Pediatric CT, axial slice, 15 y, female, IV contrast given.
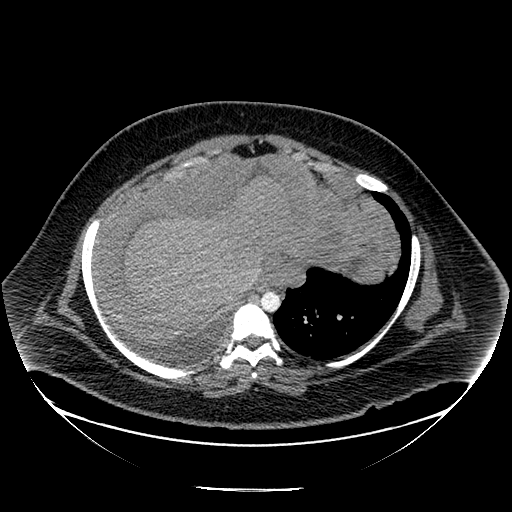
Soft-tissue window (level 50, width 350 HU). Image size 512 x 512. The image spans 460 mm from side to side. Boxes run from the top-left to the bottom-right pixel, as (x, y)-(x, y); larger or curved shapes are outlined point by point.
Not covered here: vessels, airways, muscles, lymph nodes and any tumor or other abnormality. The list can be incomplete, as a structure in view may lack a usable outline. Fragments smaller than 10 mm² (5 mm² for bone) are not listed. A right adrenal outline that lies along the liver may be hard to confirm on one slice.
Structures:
| Structure | Location |
|---|---|
| Liver | outline (256, 175) (270, 176) (285, 188) (292, 205) (293, 223) (270, 254) (254, 284) (197, 323) (177, 323) (142, 310) (123, 278) (125, 253) (136, 230) (161, 216) (199, 219) (215, 216) (225, 210) |
| Spinal canal | (245, 333)-(261, 346) |
| Left lung | outline (377, 193) (393, 201) (410, 230) (410, 264) (398, 302) (380, 328) (348, 352) (335, 357) (299, 353) (281, 337) (273, 317) (283, 304) (287, 291) (300, 288) (307, 282) (309, 270) (319, 268) (359, 286) (377, 286) (399, 268) (403, 254) (401, 233) (391, 213) (375, 198) with a hole (315, 307) (320, 316) (318, 318) (314, 315) with a hole (337, 313) (343, 315) (339, 322) (336, 319) with a hole (303, 315) (308, 316) (309, 324) (302, 323) |
| Skeleton | outline (95, 221) (98, 222) (98, 229) (94, 238) (94, 244) (92, 246) (90, 270) (96, 305) (103, 322) (107, 326) (107, 329) (118, 342) (138, 357) (159, 366) (182, 371) (185, 373) (185, 375) (176, 378) (167, 378) (142, 368) (129, 359) (114, 344) (105, 331) (87, 293) (82, 271) (82, 247) (84, 237) (89, 226); outline (266, 343) (270, 346) (276, 356) (281, 360) (280, 363) (278, 363) (275, 358) (269, 355) (261, 358) (253, 366) (247, 359) (239, 356) (235, 358) (231, 362) (230, 366) (227, 368) (223, 367) (220, 363) (223, 358) (228, 355) (227, 350) (229, 344) (231, 344) (230, 349) (232, 351) (239, 345) (250, 351) (254, 351); outline (247, 304) (253, 304) (257, 306) (265, 314) (270, 324) (273, 337) (278, 344) (278, 349) (275, 348) (273, 345) (273, 341) (271, 338) (265, 337) (263, 335) (251, 333) (240, 340) (232, 337) (234, 331) (234, 316) (241, 307); (252, 372)-(256, 377); outline (381, 334) (382, 335) (373, 346) (356, 359) (349, 363) (339, 366) (329, 365) (332, 363) (346, 360) (351, 356) (357, 354) (373, 342); outline (361, 174) (369, 176) (379, 181) (386, 188) (384, 190) (376, 190) (369, 189) (361, 185) (356, 179); outline (413, 237) (415, 237) (418, 241) (420, 249) (420, 264) (412, 291) (405, 305) (397, 315) (397, 311) (411, 272) |
| Outer skin contour | outline (217, 100) (294, 104) (339, 114) (379, 132) (413, 160) (479, 240) (508, 284) (508, 301) (494, 350) (473, 383) (466, 386) (442, 385) (388, 407) (371, 409) (358, 417) (324, 425) (263, 431) (207, 429) (130, 413) (58, 379) (31, 371) (24, 364) (2, 297) (2, 281) (32, 243) (65, 188) (108, 139) (133, 122) (176, 106) |